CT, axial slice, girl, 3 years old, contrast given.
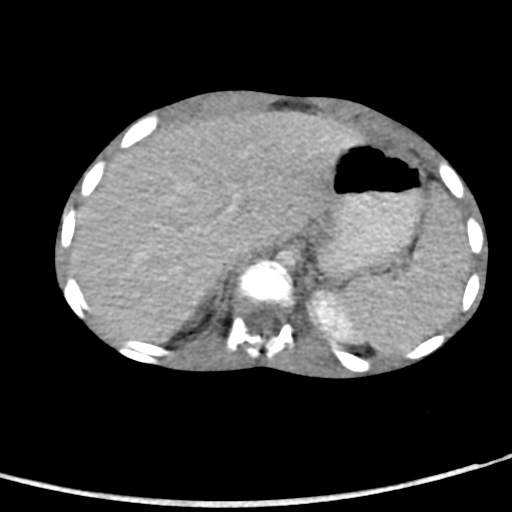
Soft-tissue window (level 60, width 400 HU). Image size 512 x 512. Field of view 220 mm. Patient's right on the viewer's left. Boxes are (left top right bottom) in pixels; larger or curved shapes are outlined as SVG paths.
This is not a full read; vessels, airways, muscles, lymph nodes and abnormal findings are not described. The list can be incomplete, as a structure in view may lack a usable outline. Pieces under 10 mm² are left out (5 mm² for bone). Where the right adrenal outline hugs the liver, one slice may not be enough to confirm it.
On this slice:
Vertebral canal: (246 307 278 335)
Liver: outline M264 113L315 116L346 126L365 137L344 145L333 156L323 210L291 237L255 246L227 266L200 304L168 339L142 341L111 329L95 314L80 291L72 263L78 217L110 163L126 149L173 125Z
Spleen: outline M430 181L440 184L449 194L465 228L470 263L461 299L454 315L430 335L401 351L382 353L366 339L341 292L357 278L402 272L408 267L422 227Z
Stomach: outline M362 141L377 144L411 160L422 169L425 179L423 213L413 241L401 256L384 265L362 269L345 280L333 281L320 272L316 259L317 239L329 213L332 164L343 148Z
Right adrenal: (207 280 223 309)
Left adrenal: (305 263 317 289)
Left kidney: (307 289 363 344)
Bone: (61 210 75 246); (65 279 88 316); (82 162 103 195); outline M149 117H155V127L141 139L127 147H122V140L129 129L138 122Z; (121 341 167 362); (228 318 261 349); (240 261 290 302); (267 325 291 357); (335 350 368 371); (407 336 443 358); (440 164 463 197); (463 275 479 310); (467 219 482 252)
Body surface (skin): outline M224 89L332 96L359 102L409 127L450 162L479 207L487 235L488 259L480 302L470 319L448 342L409 366L360 378H314L267 369L198 373L165 369L126 358L96 340L73 319L57 287L55 243L63 208L77 180L104 146L138 117L182 98Z